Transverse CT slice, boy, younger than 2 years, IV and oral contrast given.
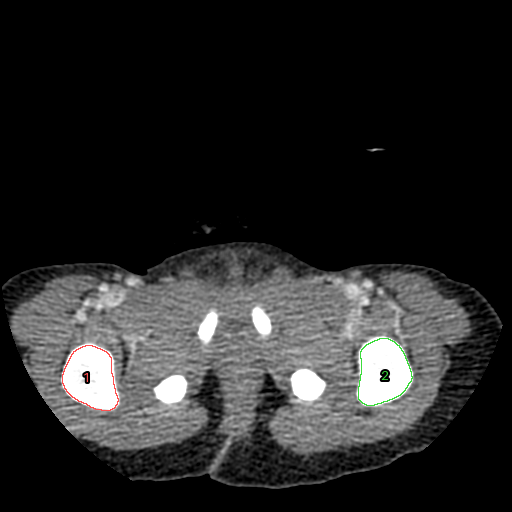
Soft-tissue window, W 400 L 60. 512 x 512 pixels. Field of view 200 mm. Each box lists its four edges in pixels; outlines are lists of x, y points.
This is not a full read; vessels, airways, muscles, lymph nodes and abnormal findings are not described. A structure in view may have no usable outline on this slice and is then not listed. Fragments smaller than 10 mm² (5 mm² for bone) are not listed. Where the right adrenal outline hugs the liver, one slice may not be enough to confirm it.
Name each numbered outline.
1: right proximal femur
2: left proximal femur
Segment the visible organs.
The right proximal femur is at outline (85, 345) (100, 348) (111, 357) (111, 372) (118, 401) (115, 407) (110, 410) (95, 409) (78, 401) (66, 391) (62, 383) (62, 374) (71, 354). Left proximal femur at outline (379, 338) (388, 338) (399, 345) (409, 365) (412, 378) (400, 395) (381, 403) (366, 405) (358, 399) (361, 373) (360, 351) (366, 344). Other bones at left=154, top=375, right=187, bottom=404; left=198, top=311, right=217, bottom=343; left=252, top=307, right=271, bottom=335; left=290, top=369, right=325, bottom=401. Outer skin contour at outline (214, 238) (267, 242) (327, 268) (374, 263) (420, 265) (468, 284) (489, 302) (498, 323) (493, 349) (477, 383) (447, 425) (422, 448) (384, 466) (322, 483) (251, 488) (204, 478) (143, 480) (122, 473) (86, 447) (41, 395) (26, 368) (1, 305) (1, 300) (4, 300) (1, 287) (26, 270) (47, 265) (98, 262) (144, 268) (174, 252).